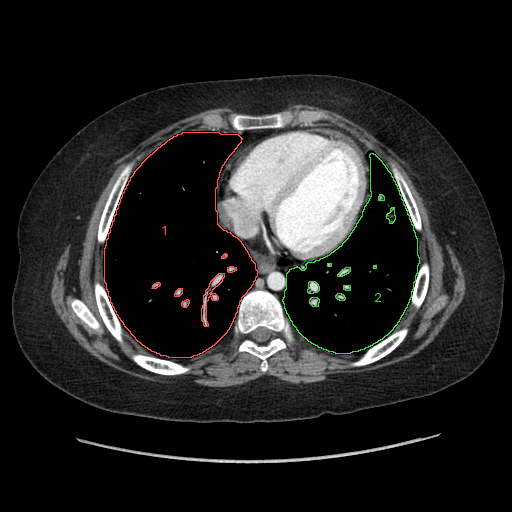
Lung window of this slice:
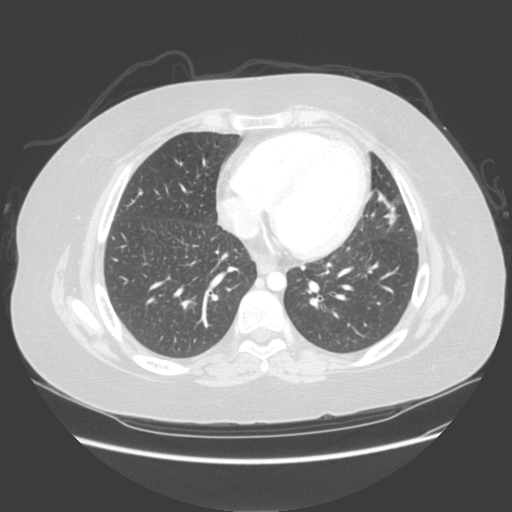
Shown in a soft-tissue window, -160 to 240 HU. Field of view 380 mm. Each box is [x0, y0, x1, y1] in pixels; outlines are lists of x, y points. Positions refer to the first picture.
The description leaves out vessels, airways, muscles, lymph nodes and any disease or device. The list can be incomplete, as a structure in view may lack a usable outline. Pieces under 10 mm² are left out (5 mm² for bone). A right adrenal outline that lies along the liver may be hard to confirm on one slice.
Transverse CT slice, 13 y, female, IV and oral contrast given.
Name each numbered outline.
1: right lung
2: left lung
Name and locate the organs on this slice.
Spinal canal: outline 260,326 266,327 270,332 269,337 265,341 258,341 253,337 253,331. Right lung: outline 182,132 219,132 238,134 242,138 219,173 215,209 217,223 241,241 255,263 257,276 241,298 229,329 214,345 191,357 168,357 137,341 116,314 104,282 104,248 120,198 134,171 158,147 with a hole 219,273 224,276 209,293 206,301 208,325 205,326 201,319 203,296; 131.9 cm². The left lung is at outline 370,153 382,161 397,185 417,238 419,263 411,297 393,329 364,349 335,353 308,341 292,324 282,301 286,273 296,266 303,270 307,262 328,255 348,237 371,195 with a hole 392,207 395,218 390,223 386,215 with a hole 346,267 349,267 350,270 338,276 with a hole 310,281 318,285 316,292 307,291 with a hole 312,297 319,300 317,306 309,302; 80.0 cm². The heart is at outline 308,127 336,130 351,138 364,154 369,183 361,210 345,238 323,255 295,260 259,250 226,230 218,219 217,197 226,162 245,142 271,130; 88.9 cm². Esophagus at outline 270,257 272,257 275,261 275,269 265,273 261,273 259,271 258,262; 1.3 cm². Right breast: outline 207,81 217,82 223,87 225,101 221,105 164,125 142,138 114,161 95,154 88,146 85,133 89,125 116,106 148,92; 29.0 cm². The left breast is at outline 322,76 362,82 403,100 437,130 442,140 440,152 429,161 409,161 355,121 318,106 310,95 310,88; 31.1 cm². Bones: outline 76,300 86,307 97,322 97,327 94,328 89,325 73,309 72,303; outline 97,285 100,286 105,292 111,308 119,323 119,339 114,336 108,329 99,312 96,301; outline 124,170 127,171 127,179 123,185 123,191 117,201 105,237 102,240 100,240 98,238 98,228 102,214 114,188 114,183; outline 136,356 147,356 160,360 166,360 186,369 181,373 174,374 157,373 140,365 134,358; outline 275,114 281,115 283,118 283,123 279,127 264,127 262,129 245,130 239,129 234,124 234,120 236,117 251,117 254,119 257,117 259,118; outline 256,291 266,292 277,301 281,309 283,323 288,326 288,335 283,329 274,330 265,325 258,325 248,331 243,331 240,329 238,319 240,305 246,296; outline 275,339 278,339 283,342 285,344 285,347 278,349 265,358 268,368 264,371 260,369 260,365 263,361 260,357 248,351 240,350 240,346 246,341 251,342 258,347 267,347; outline 403,330 405,330 404,337 391,351 369,363 360,365 356,364 374,346 390,336; outline 395,169 404,178 405,184 415,203 421,225 419,228 415,226 406,202 400,191 400,187 394,175; outline 424,266 427,267 428,271 427,289 423,300 419,305 417,305 413,301 414,287 419,272. Skin surface at outline 297,74 348,78 396,96 437,129 468,170 491,218 503,264 499,328 483,362 462,380 422,397 349,413 248,423 233,420 209,423 169,421 104,411 77,400 49,382 34,368 20,347 14,330 12,297 18,273 20,214 30,190 51,159 94,119 141,94 192,82.